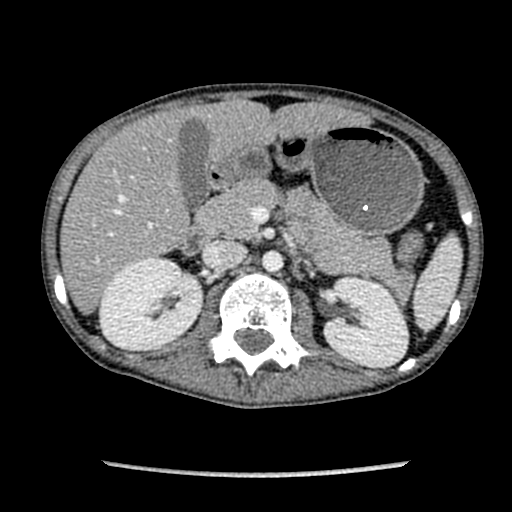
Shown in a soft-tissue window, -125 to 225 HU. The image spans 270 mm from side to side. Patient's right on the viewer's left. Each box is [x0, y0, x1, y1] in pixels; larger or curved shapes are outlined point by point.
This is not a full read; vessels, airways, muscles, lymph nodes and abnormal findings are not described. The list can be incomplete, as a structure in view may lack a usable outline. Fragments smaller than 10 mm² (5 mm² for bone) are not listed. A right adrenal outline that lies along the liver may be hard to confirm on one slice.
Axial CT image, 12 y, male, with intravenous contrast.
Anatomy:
[{"structure": "liver", "location": ["outline 240,99 259,102 271,111 293,103 323,103 366,114 371,120 367,124 337,124 315,133 295,133 270,143 249,144 239,147 226,158 214,159 210,123 198,113 185,115 174,138 177,186 189,217 182,239 168,252 145,255 123,265 103,286 94,310 90,314 80,312 64,281 60,229 69,196 90,157 120,128 148,114"], "area": "about 61.3 cm² on this slice"},
{"structure": "right kidney", "location": ["outline 148,258 171,260 184,274 195,278 202,289 201,306 191,325 167,343 147,350 123,349 111,343 102,331 100,300 110,281 123,268"], "area": "about 20.6 cm² on this slice"},
{"structure": "gallbladder", "location": ["outline 191,115 203,118 209,124 212,134 211,149 205,170 207,194 203,202 194,211 190,211 183,201 176,156 178,130 183,120"], "area": "about 7.6 cm² on this slice"},
{"structure": "duodenum", "location": ["[183, 225, 205, 256]", "[208, 163, 233, 189]"], "area": "about 3.0 cm² on this slice"},
{"structure": "pancreas", "location": ["outline 249,178 266,179 278,187 277,200 272,206 258,203 249,208 249,215 261,231 261,241 255,245 228,233 215,238 209,237 201,224 194,223 197,211 206,201 234,183", "outline 301,185 307,186 329,215 346,230 388,240 394,265 399,268 409,267 414,273 405,307 375,277 332,275 314,266 313,229 307,221 286,208 286,191"], "area": "about 24.6 cm² on this slice"},
{"structure": "stomach", "location": ["[232, 146, 272, 177]", "outline 346,126 388,132 405,142 415,154 423,176 423,195 415,213 402,226 384,233 352,230 340,223 323,204 309,169 288,173 279,166 275,147 280,140 299,135 313,136"], "area": "about 33.7 cm² on this slice"},
{"structure": "spinal canal", "location": ["[239, 330, 268, 353]"]},
{"structure": "small intestine", "location": ["outline 279,208 284,212 300,219 310,228 312,233 312,246 311,253 309,256 306,255 302,250 287,226 278,219 277,211"], "area": "about 2.1 cm² on this slice"},
{"structure": "left kidney", "location": ["outline 347,276 378,281 401,310 407,324 408,343 403,357 396,363 387,367 366,367 339,354 326,341 323,326 327,321 341,317 351,322 356,317 354,308 339,300 333,290 335,283"], "area": "about 15.5 cm² on this slice"},
{"structure": "large intestine", "location": ["[395, 228, 424, 266]"], "area": "about 2.2 cm² on this slice"},
{"structure": "spleen", "location": ["outline 452,229 456,231 462,246 459,283 441,320 435,327 424,332 417,325 413,312 416,283 437,245"], "area": "about 9.0 cm² on this slice"},
{"structure": "skeleton", "location": ["[54, 276, 65, 302]", "outline 252,274 273,280 287,293 291,307 290,334 307,352 299,358 297,365 290,363 282,367 276,360 269,358 249,374 242,362 234,356 220,362 214,358 211,340 222,331 222,298 235,282 with a hole 247,326 254,329 262,327 272,334 274,342 259,354 247,354 233,339 233,333 237,329", "[400, 359, 414, 370]", "[449, 301, 460, 323]", "[462, 212, 471, 223]"]},
{"structure": "outer skin contour", "location": ["outline 242,82 312,84 373,98 426,127 449,147 459,161 481,216 484,244 481,278 464,326 440,357 417,377 381,393 343,401 266,409 236,408 177,393 102,367 76,345 56,317 44,286 40,240 50,186 69,153 99,124 142,102 185,88"]}]